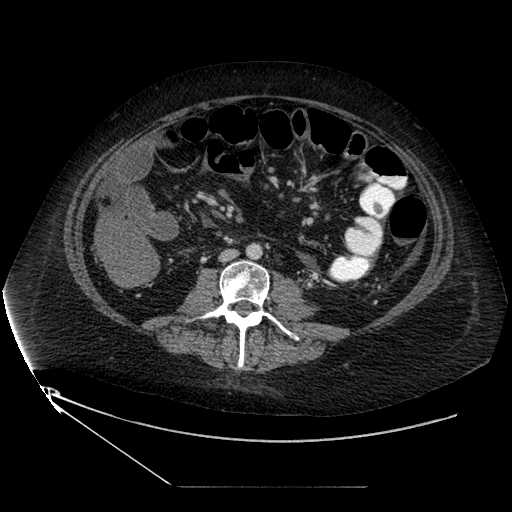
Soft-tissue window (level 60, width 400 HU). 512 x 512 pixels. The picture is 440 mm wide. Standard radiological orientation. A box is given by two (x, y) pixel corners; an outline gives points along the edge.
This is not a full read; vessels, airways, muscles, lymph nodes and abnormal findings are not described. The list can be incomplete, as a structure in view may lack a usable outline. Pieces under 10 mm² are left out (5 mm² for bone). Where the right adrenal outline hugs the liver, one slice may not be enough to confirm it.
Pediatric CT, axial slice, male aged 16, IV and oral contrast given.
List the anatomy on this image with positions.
| Organ or tissue | Where |
|---|---|
| Large intestine | outline (107, 207) (113, 207) (126, 216) (155, 250) (159, 260) (159, 271) (153, 279) (135, 287) (121, 288) (106, 273) (96, 255) (93, 236) (96, 221) (102, 210); (387, 194)-(428, 247) |
| Small intestine | outline (231, 102) (251, 105) (258, 112) (274, 106) (287, 112) (299, 104) (317, 106) (349, 121) (363, 131) (370, 142) (379, 142) (397, 152) (407, 168) (408, 181) (405, 187) (393, 192) (394, 198) (383, 217) (383, 238) (373, 266) (367, 273) (350, 281) (334, 281) (328, 276) (332, 261) (345, 252) (344, 232) (353, 224) (354, 218) (362, 215) (358, 198) (366, 183) (352, 178) (357, 163) (344, 156) (321, 153) (304, 139) (294, 141) (286, 150) (275, 151) (259, 136) (256, 137) (252, 147) (257, 166) (248, 186) (209, 173) (202, 165) (201, 143) (190, 144) (183, 140) (174, 147) (157, 150) (149, 173) (137, 183) (144, 186) (157, 210) (164, 209) (177, 220) (179, 234) (170, 240) (150, 236) (128, 214) (98, 195) (97, 187) (105, 171) (139, 138) (154, 130) (175, 128) (187, 117) (205, 116) |
| Bones | outline (243, 260) (257, 264) (266, 270) (269, 277) (267, 296) (261, 304) (248, 299) (240, 299) (229, 303) (228, 309) (235, 311) (241, 317) (246, 317) (252, 312) (262, 311) (268, 313) (293, 335) (296, 335) (298, 339) (290, 336) (274, 321) (263, 315) (259, 323) (248, 326) (245, 330) (244, 360) (243, 365) (238, 367) (240, 353) (239, 328) (228, 322) (223, 315) (202, 316) (223, 303) (219, 283) (223, 270) (229, 265) |
| Skin surface | outline (248, 60) (304, 62) (351, 74) (394, 98) (436, 140) (459, 175) (479, 215) (505, 289) (506, 303) (499, 333) (489, 358) (481, 367) (420, 397) (338, 417) (302, 414) (268, 417) (215, 411) (138, 393) (71, 371) (36, 373) (29, 367) (10, 326) (2, 300) (2, 287) (32, 221) (63, 166) (111, 112) (148, 86) (192, 68) |